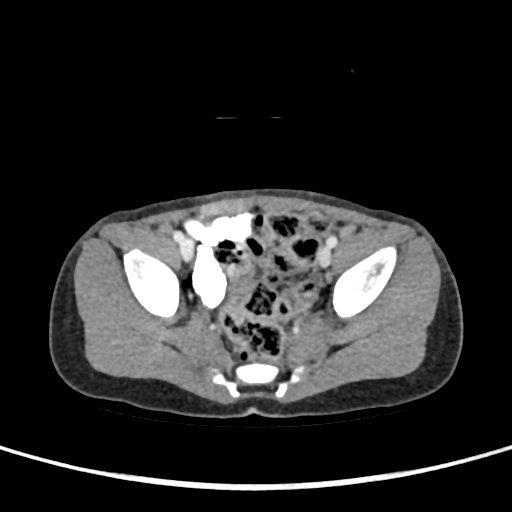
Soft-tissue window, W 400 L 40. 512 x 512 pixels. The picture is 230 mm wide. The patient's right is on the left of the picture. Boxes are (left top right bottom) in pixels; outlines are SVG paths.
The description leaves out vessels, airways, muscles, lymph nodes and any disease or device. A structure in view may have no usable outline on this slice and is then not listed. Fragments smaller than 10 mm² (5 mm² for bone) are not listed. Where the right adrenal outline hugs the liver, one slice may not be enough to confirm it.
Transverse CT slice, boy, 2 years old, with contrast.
Outlined structures:
Small intestine at outline M245 212H250L247 235L240 238L223 237L213 245L212 254L225 276L226 285L220 302L216 306L208 308L203 304L192 285V269L198 242L187 232L183 223L187 219L200 220Z; 6.3 cm². The large intestine is at outline M314 210L329 216L335 224L317 253L316 300L286 323L263 318L248 319L242 324L236 340H232L224 331L219 317L228 282L214 255L215 245L220 240L246 237L251 230L252 216L257 212L303 213Z; 20.5 cm². Rectum: (236 320 284 361); 3.5 cm². The bones are at outline M134 249L160 261L175 275L178 281L179 293L178 305L172 315L164 317L150 312L135 296L124 267V256Z; outline M218 374H220L226 382L235 384V389L239 394L237 396H233L226 385L222 383H216L213 380L214 377Z; (237 364 277 382); (276 384 286 396); outline M387 247H392L395 250V262L390 276L381 291L357 313L347 317L340 316L333 304V293L338 279L356 264Z. Skin surface: outline M254 188L300 189L336 196L405 216L432 236L455 278L463 320L459 358L449 378L438 389L403 404L336 415L291 419H206L149 411L90 397L71 387L61 377L49 347L52 295L66 256L92 225L110 214L156 202Z.